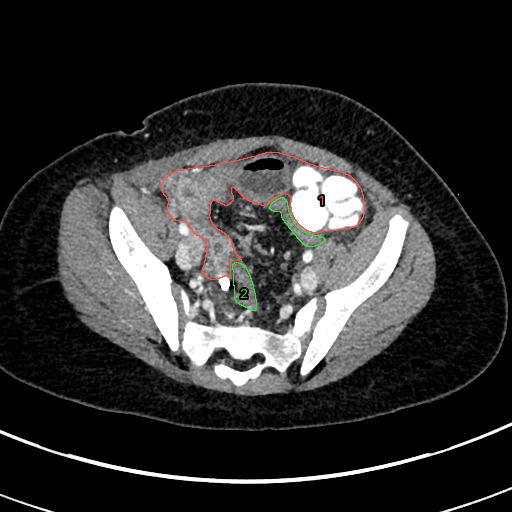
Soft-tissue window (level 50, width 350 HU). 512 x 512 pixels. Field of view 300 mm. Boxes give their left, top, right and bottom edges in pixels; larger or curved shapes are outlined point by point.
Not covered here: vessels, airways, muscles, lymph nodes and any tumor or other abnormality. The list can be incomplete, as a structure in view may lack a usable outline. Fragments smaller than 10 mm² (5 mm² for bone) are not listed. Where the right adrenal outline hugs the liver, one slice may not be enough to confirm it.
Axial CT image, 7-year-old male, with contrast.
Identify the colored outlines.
1: small intestine
2: large intestine
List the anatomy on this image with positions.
[{"structure": "small intestine", "location": ["outline (265, 152) (287, 154) (350, 175) (362, 191) (363, 217) (350, 228) (311, 232) (294, 219) (291, 198) (287, 194) (261, 205) (247, 200) (232, 187) (233, 200) (227, 205) (213, 200) (209, 216) (212, 223) (228, 235) (241, 261) (230, 263) (231, 278) (225, 275) (210, 279) (202, 272) (206, 242) (185, 221) (175, 220) (168, 214) (168, 201) (161, 184) (176, 170) (220, 164)"]},
{"structure": "large intestine", "location": ["left=232, top=262, right=256, bottom=310", "outline (280, 197) (283, 197) (287, 201) (289, 213) (295, 224) (301, 230) (309, 234) (323, 237) (325, 240) (322, 243) (315, 246) (304, 245) (284, 222) (281, 217) (281, 213) (279, 211) (273, 211) (269, 208) (270, 204)"]},
{"structure": "bones", "location": ["outline (115, 207) (122, 210) (144, 245) (169, 272) (171, 295) (177, 310) (178, 347) (175, 350) (169, 346) (138, 287) (114, 251) (109, 234) (109, 220)", "left=181, top=292, right=189, bottom=313", "outline (314, 298) (316, 308) (309, 328) (297, 338) (300, 353) (282, 371) (272, 365) (266, 365) (255, 378) (249, 378) (241, 385) (237, 385) (228, 377) (220, 377) (215, 372) (215, 367) (224, 365) (238, 372) (245, 372) (265, 363) (266, 356) (262, 352) (256, 351) (248, 357) (241, 358) (235, 357) (224, 346) (217, 346) (206, 360) (198, 365) (182, 345) (188, 322) (213, 329) (242, 326) (258, 328) (283, 337) (293, 331) (297, 313)", "outline (396, 215) (408, 223) (399, 256) (391, 273) (354, 309) (324, 356) (307, 373) (302, 374) (302, 363) (314, 329) (326, 310) (325, 296) (354, 282) (368, 268) (382, 246) (388, 232) (389, 221)"]},
{"structure": "skin surface", "location": ["outline (242, 82) (311, 85) (358, 101) (394, 127) (453, 192) (491, 248) (510, 297) (510, 323) (501, 346) (491, 363) (466, 387) (433, 403) (359, 423) (285, 431) (216, 431) (178, 427) (92, 409) (40, 391) (1, 372) (0, 217) (1, 210) (19, 188) (45, 165) (103, 132) (132, 129) (176, 100) (210, 88)"]}]